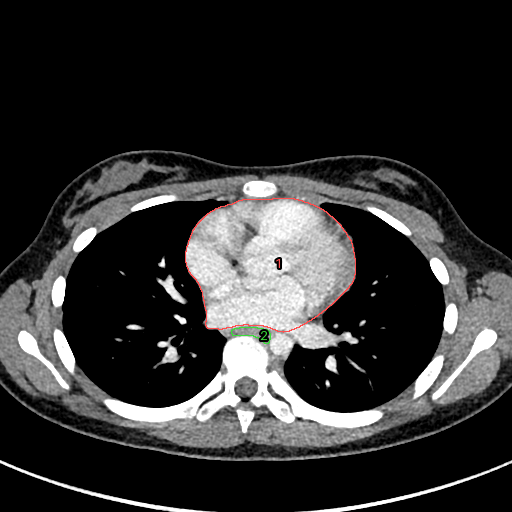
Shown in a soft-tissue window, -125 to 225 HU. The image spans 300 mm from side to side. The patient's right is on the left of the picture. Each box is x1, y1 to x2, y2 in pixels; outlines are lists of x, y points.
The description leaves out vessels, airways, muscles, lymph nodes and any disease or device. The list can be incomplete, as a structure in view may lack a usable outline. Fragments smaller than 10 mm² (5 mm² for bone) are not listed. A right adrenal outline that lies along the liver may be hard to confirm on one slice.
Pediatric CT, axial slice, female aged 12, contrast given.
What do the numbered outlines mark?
1: heart
2: esophagus
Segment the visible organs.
Right breast: outline [130, 157, 156, 158, 175, 162, 188, 166, 191, 171, 187, 179, 182, 182, 135, 189, 107, 197, 86, 210, 71, 228, 64, 229, 59, 222, 59, 212, 74, 191, 106, 164]
Right lung: outline [206, 200, 213, 200, 217, 205, 190, 230, 183, 260, 201, 293, 204, 317, 200, 329, 217, 332, 225, 340, 219, 368, 194, 395, 171, 405, 139, 405, 115, 397, 84, 372, 64, 332, 63, 304, 72, 265, 98, 234, 134, 212, 169, 202] with a hole [168, 274, 173, 277, 177, 290, 187, 299, 185, 304, 173, 300, 158, 282] with a hole [175, 314, 183, 316, 187, 322, 181, 325] with a hole [170, 335, 175, 336, 172, 342, 180, 356, 173, 363, 163, 363, 161, 357, 165, 350, 156, 344]
Heart: outline [272, 198, 308, 202, 326, 211, 341, 225, 353, 247, 353, 281, 325, 310, 289, 331, 247, 324, 207, 328, 202, 292, 185, 262, 192, 230, 215, 208, 242, 199]
Esophagus: outline [239, 327, 257, 327, 267, 329, 270, 333, 269, 342, 264, 343, 260, 339, 252, 335, 232, 335, 231, 330]
Spinal canal: x1=235 y1=378 x2=256 y2=397
Left lung: outline [327, 204, 362, 210, 402, 234, 424, 257, 443, 295, 441, 333, 427, 364, 393, 397, 353, 411, 325, 409, 308, 402, 292, 386, 284, 371, 287, 360, 297, 347, 306, 350, 338, 349, 342, 343, 355, 345, 361, 339, 349, 330, 338, 333, 324, 324, 324, 315, 351, 290, 357, 274, 354, 239, 326, 209] with a hole [329, 353, 336, 356, 337, 373, 328, 371, 323, 365]
Left breast: outline [369, 167, 388, 167, 401, 172, 419, 184, 428, 196, 429, 200, 416, 199, 388, 186, 383, 186, 378, 190, 372, 190, 358, 185, 352, 180, 352, 177, 357, 171]
Bones: outline [23, 330, 34, 338, 39, 352, 55, 368, 62, 379, 67, 384, 67, 388, 63, 387, 58, 382, 50, 369, 43, 362, 34, 355, 26, 352, 20, 346, 18, 341, 18, 335]; x1=51 y1=276 x2=65 y2=306; outline [57, 329, 63, 334, 73, 355, 74, 364, 72, 371, 70, 371, 64, 365, 57, 352, 54, 342, 54, 332]; outline [89, 228, 94, 228, 96, 231, 92, 239, 82, 249, 78, 251, 74, 250, 73, 245, 78, 236]; outline [218, 373, 220, 374, 220, 388, 204, 399, 197, 408, 191, 412, 190, 417, 186, 416, 173, 418, 162, 422, 134, 420, 114, 412, 105, 403, 105, 400, 109, 399, 146, 408, 166, 408, 174, 406, 181, 404, 198, 394]; x1=132 y1=196 x2=174 y2=210; outline [241, 336, 250, 337, 265, 350, 267, 354, 266, 389, 274, 399, 287, 405, 288, 414, 292, 421, 283, 421, 266, 404, 257, 406, 251, 401, 258, 390, 258, 383, 247, 375, 243, 375, 234, 383, 233, 390, 239, 398, 234, 406, 226, 404, 206, 419, 200, 420, 197, 418, 202, 407, 225, 390, 228, 369, 223, 359, 224, 350, 230, 340]; x1=237 y1=409 x2=253 y2=432; x1=244 y1=181 x2=274 y2=196; outline [274, 371, 298, 397, 311, 406, 336, 413, 354, 413, 375, 410, 380, 412, 381, 416, 369, 424, 357, 427, 331, 426, 298, 416, 292, 410, 291, 404, 272, 387, 270, 376]; outline [368, 208, 376, 208, 384, 211, 401, 222, 410, 231, 410, 233, 403, 233, 370, 211]; outline [438, 356, 442, 356, 443, 358, 442, 366, 439, 373, 431, 385, 422, 394, 415, 397, 415, 384, 418, 377, 428, 365]; x1=430 y1=258 x2=448 y2=283; outline [484, 329, 491, 329, 495, 332, 495, 341, 488, 348, 479, 351, 464, 366, 445, 391, 434, 399, 432, 397, 433, 394, 465, 360, 472, 348, 477, 335]; x1=444 y1=304 x2=457 y2=333
Skin surface: outline [135, 150, 184, 152, 239, 166, 272, 166, 329, 156, 364, 154, 392, 158, 417, 169, 443, 192, 473, 233, 510, 256, 510, 391, 466, 420, 422, 439, 357, 455, 293, 461, 218, 461, 135, 449, 82, 435, 34, 413, 0, 386, 1, 268, 32, 241, 54, 201, 71, 181, 106, 158]